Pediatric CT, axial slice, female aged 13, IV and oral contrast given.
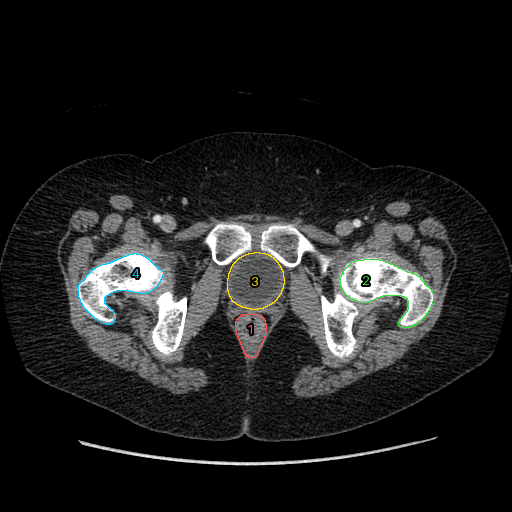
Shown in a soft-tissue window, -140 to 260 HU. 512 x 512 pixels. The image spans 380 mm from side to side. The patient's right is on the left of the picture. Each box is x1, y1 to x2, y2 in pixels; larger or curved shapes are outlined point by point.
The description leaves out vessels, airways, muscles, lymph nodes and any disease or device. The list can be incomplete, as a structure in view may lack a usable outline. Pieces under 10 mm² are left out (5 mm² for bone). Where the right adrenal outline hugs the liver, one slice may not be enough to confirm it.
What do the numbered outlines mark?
1: rectum
2: left proximal femur
3: urinary bladder
4: right proximal femur
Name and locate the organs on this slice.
- Urinary bladder: outline [254, 252, 265, 253, 273, 257, 280, 265, 284, 277, 283, 288, 277, 299, 271, 304, 258, 309, 250, 309, 236, 304, 231, 300, 227, 290, 227, 278, 232, 264, 239, 257]
- Rectum: x1=235 y1=314 x2=266 y2=358
- Right proximal femur: outline [133, 253, 148, 258, 163, 271, 163, 275, 157, 286, 149, 292, 117, 290, 107, 295, 104, 302, 115, 313, 115, 319, 110, 324, 103, 323, 95, 319, 83, 307, 78, 297, 78, 284, 95, 267]
- Left proximal femur: outline [363, 259, 383, 260, 419, 276, 433, 293, 433, 301, 426, 315, 410, 327, 401, 327, 398, 325, 398, 321, 408, 308, 408, 301, 405, 297, 384, 295, 368, 302, 361, 302, 347, 296, 340, 286, 340, 276, 351, 262]
- Other bones: x1=152 y1=292 x2=186 y2=353; x1=206 y1=224 x2=251 y2=264; x1=262 y1=226 x2=312 y2=266; x1=321 y1=294 x2=357 y2=356; x1=323 y1=258 x2=327 y2=270
- Skin surface: outline [230, 132, 310, 138, 370, 166, 420, 168, 448, 178, 468, 191, 494, 221, 511, 257, 509, 297, 489, 356, 465, 375, 393, 415, 343, 433, 300, 441, 260, 441, 249, 437, 205, 441, 158, 433, 56, 389, 33, 375, 12, 332, 1, 292, 0, 271, 1, 248, 30, 197, 54, 174, 82, 160, 112, 154, 155, 158, 195, 140]